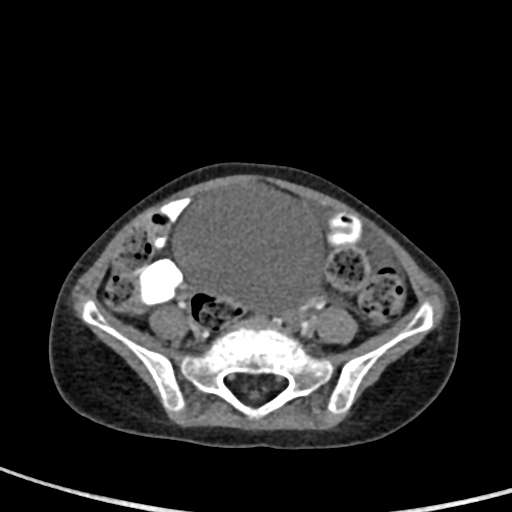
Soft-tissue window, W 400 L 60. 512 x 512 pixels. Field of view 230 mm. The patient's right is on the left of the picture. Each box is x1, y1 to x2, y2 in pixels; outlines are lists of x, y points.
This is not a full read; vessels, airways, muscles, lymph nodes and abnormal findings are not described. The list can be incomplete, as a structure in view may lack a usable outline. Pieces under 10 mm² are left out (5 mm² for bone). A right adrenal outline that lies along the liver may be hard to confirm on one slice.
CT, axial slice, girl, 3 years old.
Structures:
| Label | Position |
|---|---|
| Large bowel | outline [139, 220, 148, 223, 154, 248, 152, 259, 136, 268, 132, 273, 137, 278, 138, 294, 145, 309, 136, 314, 123, 314, 110, 309, 104, 303, 101, 291, 108, 277, 112, 255, 118, 242, 127, 229]; x1=186 y1=290 x2=248 y2=332; outline [346, 244, 362, 248, 374, 269, 387, 263, 403, 273, 407, 285, 407, 298, 401, 314, 395, 321, 382, 326, 370, 324, 359, 309, 358, 293, 338, 289, 327, 281, 324, 270, 328, 254, 338, 246] |
| Small bowel | outline [184, 197, 192, 199, 173, 226, 170, 248, 173, 259, 190, 283, 191, 290, 178, 301, 148, 308, 142, 301, 139, 279, 134, 274, 137, 269, 150, 263, 156, 254, 152, 226, 143, 218, 160, 205]; x1=324 y1=209 x2=364 y2=249 |
| Bladder | outline [234, 185, 258, 185, 278, 190, 300, 201, 316, 215, 324, 238, 323, 268, 315, 289, 297, 306, 268, 311, 236, 303, 196, 284, 178, 264, 173, 250, 173, 235, 184, 212, 208, 192] |
| Bone | outline [88, 302, 91, 302, 98, 308, 107, 325, 125, 340, 151, 352, 157, 353, 168, 361, 182, 399, 182, 405, 178, 409, 172, 410, 167, 407, 149, 369, 124, 340, 105, 329, 88, 322, 84, 318, 84, 307]; outline [241, 329, 255, 332, 272, 330, 281, 334, 310, 359, 329, 364, 329, 375, 306, 394, 293, 397, 258, 416, 242, 411, 215, 393, 197, 388, 184, 378, 181, 365, 185, 359, 205, 357, 218, 341] with a hole [235, 371, 275, 373, 285, 377, 288, 385, 273, 399, 252, 409, 242, 404, 223, 382, 228, 373]; outline [424, 305, 429, 306, 431, 309, 430, 326, 422, 331, 412, 333, 390, 345, 375, 359, 362, 376, 347, 408, 342, 412, 330, 409, 330, 401, 346, 364, 355, 358, 376, 350, 397, 337, 405, 330, 407, 324] |
| Body surface (skin) | outline [227, 162, 288, 166, 332, 182, 392, 224, 444, 272, 459, 305, 457, 354, 449, 378, 439, 394, 406, 425, 374, 441, 345, 448, 224, 449, 117, 431, 88, 419, 64, 400, 52, 376, 48, 346, 54, 306, 74, 264, 109, 226, 158, 188, 197, 168] |